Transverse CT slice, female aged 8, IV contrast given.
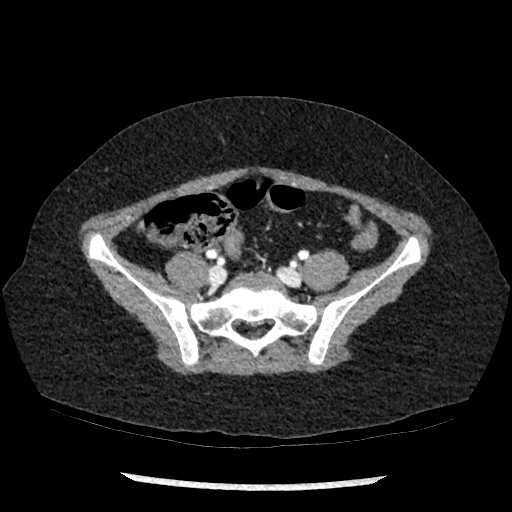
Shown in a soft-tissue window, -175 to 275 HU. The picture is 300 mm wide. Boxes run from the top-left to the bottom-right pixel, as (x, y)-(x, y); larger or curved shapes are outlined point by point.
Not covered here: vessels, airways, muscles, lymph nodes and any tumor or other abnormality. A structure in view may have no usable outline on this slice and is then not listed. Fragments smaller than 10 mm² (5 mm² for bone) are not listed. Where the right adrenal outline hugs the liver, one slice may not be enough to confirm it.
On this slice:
- Large bowel: outline (196, 192) (219, 194) (239, 213) (234, 227) (244, 233) (244, 243) (236, 262) (227, 257) (221, 244) (202, 252) (170, 249) (141, 234) (138, 220) (152, 206) (163, 199); (267, 183)-(307, 211); outline (351, 202) (355, 202) (358, 205) (360, 209) (360, 218) (363, 222) (371, 218) (375, 218) (377, 222) (377, 226) (379, 228) (379, 240) (377, 244) (369, 251) (359, 252) (353, 250) (349, 246) (348, 240) (356, 230) (345, 223) (341, 218) (340, 214) (347, 213) (349, 211) (348, 204)
- Small bowel: (224, 177)-(273, 211)
- Bone: outline (96, 234) (101, 236) (113, 257) (134, 279) (154, 293) (163, 297) (176, 299) (184, 305) (187, 322) (197, 342) (198, 357) (194, 363) (187, 364) (183, 361) (178, 340) (158, 306) (120, 270) (89, 256) (90, 241); outline (240, 287) (256, 292) (276, 290) (291, 302) (313, 306) (316, 319) (306, 333) (282, 334) (260, 348) (256, 355) (224, 335) (212, 335) (200, 329) (191, 317) (191, 306) (195, 303) (215, 301) with a hole (265, 317) (273, 318) (275, 324) (258, 340) (241, 337) (230, 325) (236, 318) (256, 321); outline (411, 237) (417, 240) (420, 249) (419, 260) (395, 269) (360, 296) (344, 314) (333, 331) (322, 361) (318, 364) (311, 362) (308, 353) (314, 335) (321, 323) (324, 309) (333, 301) (354, 294) (370, 285) (393, 264)
- Body surface (skin): outline (228, 96) (298, 98) (360, 114) (412, 148) (468, 204) (495, 250) (510, 286) (510, 296) (489, 358) (465, 398) (389, 425) (305, 439) (269, 439) (220, 433) (166, 432) (129, 425) (57, 403) (38, 388) (16, 343) (2, 289) (22, 260) (32, 224) (42, 204) (99, 147) (131, 124) (182, 104)